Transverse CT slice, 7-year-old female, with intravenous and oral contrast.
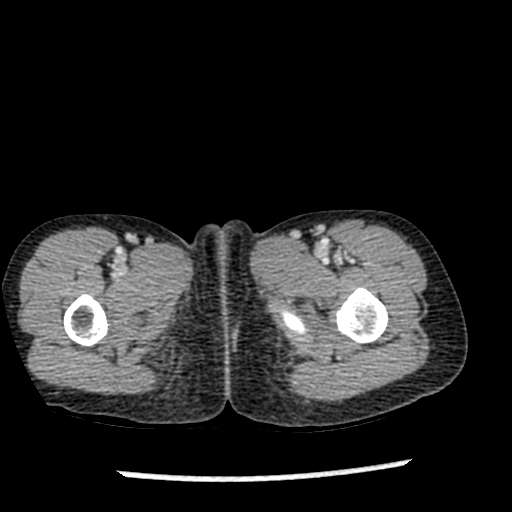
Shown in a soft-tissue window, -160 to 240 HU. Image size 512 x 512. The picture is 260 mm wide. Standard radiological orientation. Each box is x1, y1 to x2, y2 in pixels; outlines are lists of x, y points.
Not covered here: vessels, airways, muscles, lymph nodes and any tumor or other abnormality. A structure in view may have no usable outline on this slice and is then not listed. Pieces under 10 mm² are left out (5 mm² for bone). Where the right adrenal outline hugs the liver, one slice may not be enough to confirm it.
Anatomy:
- Upper right femur: x1=64 y1=294 x2=106 y2=345; area 4.3 cm²
- Upper left femur: x1=337 y1=288 x2=388 y2=343; area 5.2 cm²
- Remaining bones: x1=283 y1=312 x2=304 y2=333
- Body surface (skin): outline [359, 209, 395, 214, 424, 234, 453, 284, 467, 332, 465, 361, 449, 385, 409, 405, 362, 421, 324, 427, 283, 427, 227, 412, 197, 423, 153, 425, 62, 409, 49, 402, 33, 381, 1, 299, 1, 274, 19, 243, 36, 227, 62, 216, 137, 216, 178, 234, 188, 235, 219, 222, 239, 221, 267, 228, 309, 212]